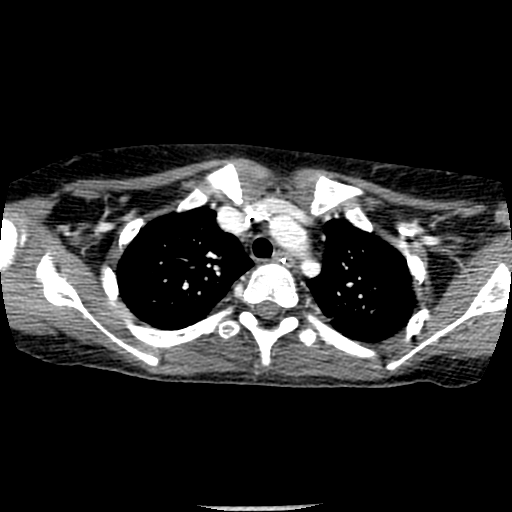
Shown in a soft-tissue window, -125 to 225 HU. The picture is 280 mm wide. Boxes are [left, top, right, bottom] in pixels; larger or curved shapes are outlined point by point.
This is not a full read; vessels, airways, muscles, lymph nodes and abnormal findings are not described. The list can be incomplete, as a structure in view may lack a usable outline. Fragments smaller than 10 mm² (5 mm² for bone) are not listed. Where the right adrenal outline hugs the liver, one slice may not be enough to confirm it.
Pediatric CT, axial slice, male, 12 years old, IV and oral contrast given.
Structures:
Vertebral canal at [258, 301, 278, 319]. Right lung: outline 196,208 214,212 217,227 237,239 252,265 232,282 203,317 178,328 156,327 137,316 124,301 118,284 118,264 132,241 150,222 with a hole 210,250 222,256 224,266 218,278 205,266 208,260 204,254. Left lung at outline 333,219 344,220 372,233 398,251 405,260 413,307 406,323 384,339 362,341 337,330 308,286 308,281 322,270 325,225. The esophagus is at [279, 256, 288, 265]. The bone is at outline 4,219 11,222 15,228 16,244 13,249 13,254 10,258 11,262 1,267 0,246 1,240 3,238 2,228; outline 45,255 49,256 53,271 60,278 64,278 64,280 74,289 82,306 95,321 124,344 156,358 157,363 154,365 149,364 128,351 114,341 89,318 84,316 79,309 68,305 55,305 50,302 43,293 44,287 42,279 36,274 37,267; outline 108,268 112,271 117,285 117,293 115,298 112,300 109,299 103,285 104,272; [119, 219, 143, 244]; outline 226,311 229,312 223,315 217,323 219,325 223,322 230,321 236,324 238,330 232,337 225,339 219,333 219,325 217,324 207,333 201,333 188,341 168,347 154,346 142,341 132,332 128,324 128,322 130,322 137,328 147,327 160,331 176,331 192,326 210,316; [178, 189, 206, 210]; outline 228,164 232,164 236,171 238,181 240,183 239,186 241,190 241,203 236,203 221,189 214,190 212,187 210,176 214,172; outline 243,312 249,312 257,321 256,327 262,331 273,332 280,326 280,323 285,318 294,317 297,320 297,325 293,329 280,335 271,344 269,350 269,361 267,364 265,364 262,361 262,352 254,335 240,321 240,315; outline 268,264 277,264 284,267 289,272 295,288 294,292 297,296 297,301 294,305 284,307 278,304 275,301 273,289 271,290 271,293 266,296 270,299 263,299 257,303 250,303 244,299 251,287 252,274 259,267; [300, 330, 315, 345]; outline 310,316 348,340 369,350 372,353 372,355 358,356 355,354 351,354 336,347 332,343 327,342 323,339 317,327 310,321; outline 320,176 323,176 332,181 347,186 357,188 359,192 340,201 336,205 324,212 316,215 312,213 311,207 312,202 315,199 314,193 316,190 316,183; [346, 208, 372, 231]; outline 501,263 508,269 509,273 506,303 503,308 494,311 485,311 470,316 414,352 394,368 389,369 387,367 389,364 401,359 437,332 459,319 468,310 480,290 487,283; outline 404,250 406,250 407,253 411,256 416,256 422,262 425,273 424,278 421,282 412,273 408,265 406,253; outline 423,309 427,311 428,316 423,320 419,331 416,334 413,333 408,339 407,327 409,321 415,314. The body surface (skin) is at outline 158,143 253,144 455,171 494,181 510,211 510,302 481,374 473,382 460,387 428,383 384,388 182,383 58,365 26,353 14,338 1,301 1,210 11,187 24,175 69,156 105,148.